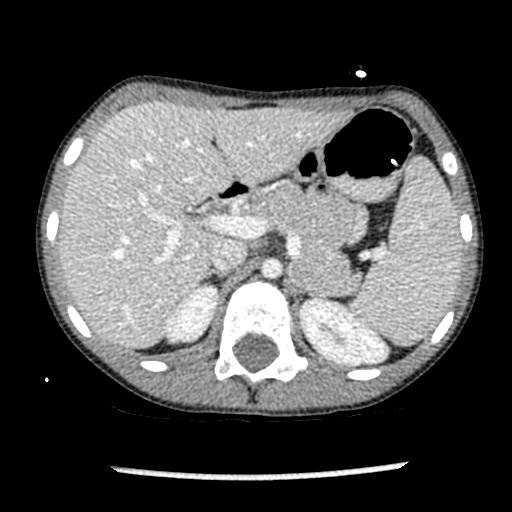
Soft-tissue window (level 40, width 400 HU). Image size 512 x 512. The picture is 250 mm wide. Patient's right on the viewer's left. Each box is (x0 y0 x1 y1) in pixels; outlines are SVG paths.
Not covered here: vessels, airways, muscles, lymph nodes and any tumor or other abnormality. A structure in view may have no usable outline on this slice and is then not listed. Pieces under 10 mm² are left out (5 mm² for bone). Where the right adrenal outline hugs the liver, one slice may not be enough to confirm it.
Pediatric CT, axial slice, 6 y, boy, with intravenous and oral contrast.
Structures:
[{"structure": "vertebral canal", "location": ["(234 334 275 370)"]},
{"structure": "liver", "location": ["outline M151 102L201 110L352 108L353 111L288 170L259 185H246L235 180L213 193L202 205L190 209L200 218L205 232L211 273L173 308L155 342L139 348H124L103 338L82 313L62 263L59 222L70 179L106 122L130 107Z"]},
{"structure": "spleen", "location": ["outline M417 153L434 166L447 188L457 219L458 260L453 292L439 317L415 342L400 345L374 331L348 306V301L360 291L370 268L389 246L406 169Z"]},
{"structure": "stomach", "location": ["outline M376 107L395 112L413 130L411 149L392 192L377 200H359L346 197L324 180L309 187L294 184V171L302 158L357 113Z"]},
{"structure": "pancreas", "location": ["outline M265 190H291L310 197L318 205L327 218L347 263V270L341 279L316 281L310 276L306 266L304 243L297 229L292 225L281 224L273 216L253 206V198Z"]},
{"structure": "right kidney", "location": ["(165 284 217 342)"]},
{"structure": "left kidney", "location": ["outline M312 299L332 301L352 312L384 340L388 352L383 359L354 366L316 351L300 323L301 307L307 300Z"]},
{"structure": "bone", "location": ["(46 212 58 239)", "(64 138 82 164)", "(68 306 89 336)", "(144 362 164 370)", "outline M253 282L270 284L282 294L286 302L293 350L298 357L307 361L305 368L299 369L288 380L274 377L253 380L248 375L266 368L279 355L277 344L270 336L252 329L236 339L231 347L233 355L246 372L222 379L216 375L215 366L220 357L224 319L229 302L237 289Z", "(351 371 376 378)", "(432 312 453 342)", "(442 153 457 174)", "(459 214 472 240)"]},
{"structure": "body surface (skin)", "location": ["outline M141 75L169 76L253 90H290L367 82L402 86L427 100L454 136L467 161L478 197L483 233V261L477 295L461 331L446 352L416 380L380 403L309 417L189 413L168 409L132 393L90 362L64 333L44 293L36 257L38 205L52 158L71 127L110 87Z"]}]